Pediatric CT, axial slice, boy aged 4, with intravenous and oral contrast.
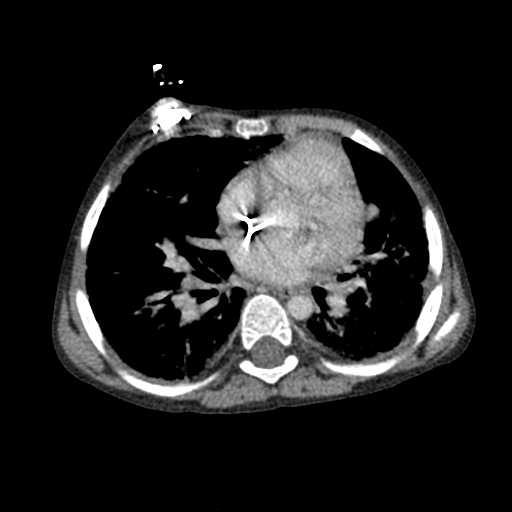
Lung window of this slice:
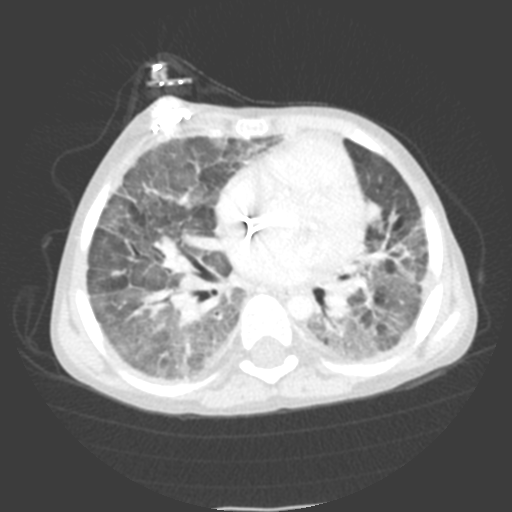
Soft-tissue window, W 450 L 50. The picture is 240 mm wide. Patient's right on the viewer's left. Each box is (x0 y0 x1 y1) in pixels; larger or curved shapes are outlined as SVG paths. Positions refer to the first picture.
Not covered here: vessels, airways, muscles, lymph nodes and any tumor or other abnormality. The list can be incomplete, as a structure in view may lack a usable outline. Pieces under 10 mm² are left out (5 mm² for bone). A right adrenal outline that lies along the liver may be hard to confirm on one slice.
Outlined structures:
Spinal canal: (251 337 284 367)
Right lung: outline M197 136L208 138L218 146L230 138L250 145L237 158L240 167L219 190L213 206V236L196 235L185 229L181 234L183 245L208 253L220 252L227 259L230 270L226 274L219 273L202 260L201 254L195 255L193 260L188 258L175 239L163 235L153 242L161 253L159 265L170 270L172 275L176 274L179 282L175 287L143 291L139 298L141 304L130 316L145 315L141 321L145 331L151 335L166 329L173 319L181 326L198 321L233 291L243 292L244 297L235 327L204 368L191 376L165 379L133 366L126 357L135 345L132 342L112 343L96 318L86 283L88 251L103 210L138 159L171 140Z with a hole M144 183L176 197L192 187L191 206L187 208L152 192L146 193Z
Left lung: (332 340 367 359); outline M345 139L389 162L413 193L421 215L418 226L425 238L427 263L418 282L421 288L419 309L397 342L384 349L378 348L372 339L376 333L374 327L366 328L354 311L377 308L372 298L374 273L383 261L391 257L390 252H400L392 259L397 265L404 258L412 260L414 256L401 242L386 250L384 241L377 250H368L366 229L380 218V208L365 199L344 146Z
Heart: outline M302 137L325 138L345 152L363 201V249L339 267L305 281L285 284L251 281L236 269L222 240L218 212L220 197L243 170L268 156L280 144Z
Esophagus: (276 288 296 299)
Bones: outline M78 291L82 292L85 296L94 319L98 325L101 334V346L103 352L97 348L84 327L76 303V294Z; outline M105 186H108V189L103 206L99 213L89 241L87 245L84 248H82L81 236L86 216L98 195Z; outline M123 372L129 376L150 384L169 387L200 384L212 377L211 379L199 385L196 388L172 396L160 395L137 387L130 383L124 377L122 373Z; (238 118 266 135); outline M289 356H294L296 358L297 362L295 366L289 371L279 376L273 382H268L261 377L244 371L240 367L241 363L244 361H248L256 368L271 369L281 366Z; (242 294 290 348); outline M393 359L396 361L390 367L384 371L373 375H355L343 373L340 371H335L325 364L329 363L337 366H366L387 362Z; (351 130 380 151); outline M440 285L442 289L441 300L434 322L424 337L417 342V321L426 300L432 291L437 286Z; (425 210 442 274); (435 312 458 339)
Skin surface: outline M165 98L238 109H332L359 117L387 134L426 180L461 255L475 313L472 334L462 352L443 365L374 393L236 414L149 409L114 397L72 374L56 352L52 316L60 269L76 215L94 176L120 136L146 109Z